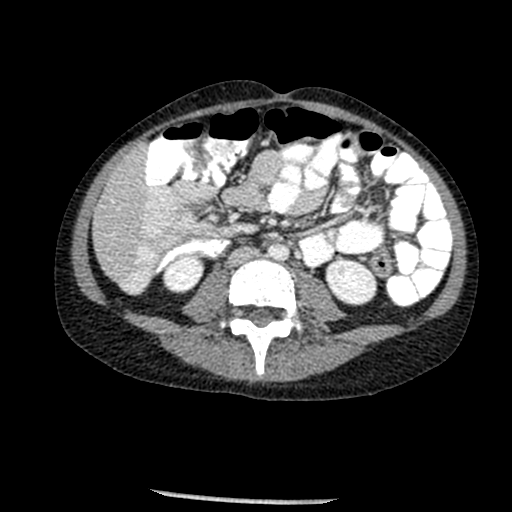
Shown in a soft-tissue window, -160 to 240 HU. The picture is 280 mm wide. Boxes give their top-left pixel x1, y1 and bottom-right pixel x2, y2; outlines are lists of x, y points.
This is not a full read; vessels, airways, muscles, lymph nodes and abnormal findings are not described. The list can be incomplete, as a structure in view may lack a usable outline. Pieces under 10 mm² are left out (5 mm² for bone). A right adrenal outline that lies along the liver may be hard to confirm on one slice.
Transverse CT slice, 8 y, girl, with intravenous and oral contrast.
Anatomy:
Liver: outline [140, 142, 146, 145, 144, 178, 147, 185, 141, 242, 131, 269, 122, 279, 116, 280, 104, 270, 96, 250, 96, 206, 119, 162]; 15.3 cm². The small intestine is at outline [283, 103, 312, 106, 371, 127, 398, 143, 418, 163, 441, 198, 451, 231, 449, 261, 434, 287, 415, 303, 399, 307, 385, 288, 396, 270, 394, 256, 385, 243, 367, 253, 335, 252, 328, 261, 311, 269, 304, 262, 296, 243, 244, 231, 193, 233, 173, 239, 159, 250, 146, 287, 139, 293, 121, 291, 120, 282, 134, 269, 142, 250, 150, 190, 187, 181, 215, 189, 224, 188, 252, 152, 260, 135, 264, 111]; 98.5 cm². Large intestine at outline [247, 106, 257, 110, 257, 131, 248, 151, 235, 162, 220, 187, 196, 178, 148, 185, 147, 154, 150, 142, 159, 129, 192, 116]; outline [192, 239, 228, 239, 229, 242, 214, 257, 191, 253, 181, 253, 171, 260, 160, 273, 156, 273, 156, 269, 160, 261, 169, 249, 181, 242]; outline [381, 247, 387, 248, 392, 261, 391, 273, 383, 278, 376, 276, 368, 266, 368, 262, 371, 255, 376, 249]; 24.5 cm². Right kidney: outline [180, 257, 195, 258, 202, 265, 202, 271, 197, 282, 190, 289, 181, 292, 170, 289, 164, 282, 164, 272, 166, 268, 171, 262]; 3.2 cm². Left kidney: outline [339, 259, 348, 259, 357, 262, 365, 266, 373, 274, 376, 281, 376, 290, 369, 300, 361, 304, 345, 303, 332, 292, 326, 281, 326, 269, 329, 264]; 5.4 cm². Bones: outline [258, 260, 277, 264, 287, 271, 289, 278, 293, 281, 293, 294, 296, 303, 294, 311, 291, 312, 284, 307, 267, 304, 247, 303, 237, 305, 229, 300, 230, 285, 234, 276, 244, 265]; outline [236, 319, 248, 320, 258, 328, 264, 328, 271, 322, 283, 321, 286, 319, 288, 319, 292, 323, 289, 329, 289, 333, 286, 336, 282, 337, 275, 335, 270, 338, 265, 351, 263, 372, 261, 374, 257, 372, 255, 354, 248, 335, 246, 333, 235, 334, 231, 330, 231, 323]. Skin surface at outline [230, 80, 249, 80, 281, 92, 318, 87, 352, 96, 413, 134, 449, 172, 463, 196, 475, 230, 478, 277, 465, 333, 455, 350, 439, 365, 401, 385, 371, 395, 325, 401, 272, 401, 180, 389, 135, 379, 94, 358, 68, 336, 56, 307, 54, 260, 62, 218, 80, 180, 98, 156, 140, 120, 189, 92].